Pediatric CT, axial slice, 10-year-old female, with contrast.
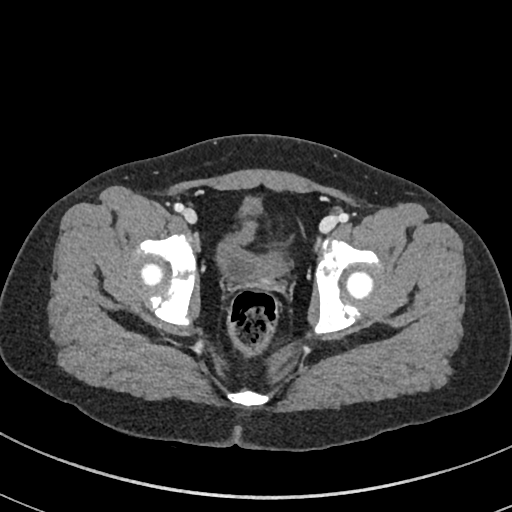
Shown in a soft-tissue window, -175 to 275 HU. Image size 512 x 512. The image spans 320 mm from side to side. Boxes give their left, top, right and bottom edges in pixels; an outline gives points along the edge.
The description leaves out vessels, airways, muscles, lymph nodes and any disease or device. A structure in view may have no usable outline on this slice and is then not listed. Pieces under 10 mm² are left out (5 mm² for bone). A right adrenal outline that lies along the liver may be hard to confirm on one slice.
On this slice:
| Label | Position |
|---|---|
| Urinary bladder | outline (246, 195) (261, 198) (263, 210) (257, 215) (255, 239) (243, 247) (248, 252) (257, 255) (262, 255) (271, 248) (284, 250) (289, 260) (290, 270) (283, 277) (261, 282) (236, 282) (224, 276) (216, 265) (217, 244) (226, 234) (237, 231) (241, 227) (237, 214) |
| Rectum | outline (247, 288) (262, 289) (271, 293) (275, 297) (278, 308) (278, 323) (273, 339) (264, 352) (254, 357) (243, 354) (234, 346) (228, 337) (226, 326) (228, 306) (232, 298) (238, 291) |
| Uterus and cervix | outline (282, 279) (287, 282) (285, 290) (283, 292) (268, 290) (260, 287) (243, 287) (236, 290) (234, 289) (234, 287) (239, 283) (257, 284) (273, 282) |
| Right proximal femur | left=141, top=263, right=163, bottom=286 |
| Left proximal femur | left=345, top=271, right=374, bottom=299 |
| Other bones | outline (175, 234) (185, 237) (195, 260) (195, 268) (192, 272) (194, 283) (185, 315) (188, 320) (187, 324) (171, 323) (156, 315) (150, 299) (154, 296) (159, 296) (163, 302) (169, 297) (167, 293) (171, 285) (172, 267) (170, 262) (162, 256) (149, 252) (145, 253) (140, 248) (140, 244) (145, 240) (161, 240); left=228, top=391, right=267, bottom=405; outline (333, 240) (342, 241) (358, 250) (369, 250) (374, 253) (378, 260) (376, 263) (349, 263) (341, 271) (337, 279) (339, 299) (344, 305) (353, 306) (359, 315) (354, 317) (354, 321) (350, 325) (342, 329) (318, 333) (315, 328) (319, 321) (320, 300) (316, 272) (319, 263) (324, 258) (324, 253) (331, 250) |
| Outer skin contour | outline (236, 134) (290, 136) (344, 152) (425, 189) (475, 231) (491, 254) (510, 297) (511, 309) (510, 369) (487, 398) (469, 409) (429, 423) (308, 453) (204, 447) (149, 441) (114, 431) (34, 387) (1, 362) (1, 284) (24, 240) (53, 204) (94, 176) (116, 166) (211, 138) |